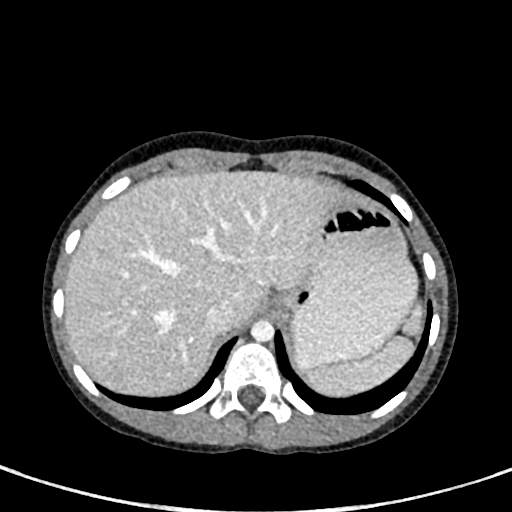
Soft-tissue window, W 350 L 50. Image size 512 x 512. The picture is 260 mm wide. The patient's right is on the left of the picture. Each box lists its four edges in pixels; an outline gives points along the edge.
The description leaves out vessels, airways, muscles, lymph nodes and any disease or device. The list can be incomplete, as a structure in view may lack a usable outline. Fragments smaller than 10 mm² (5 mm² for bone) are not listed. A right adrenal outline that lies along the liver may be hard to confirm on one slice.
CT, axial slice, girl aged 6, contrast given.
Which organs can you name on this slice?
Liver, right lung, vertebral canal, esophagus, left lung, stomach and spleen.
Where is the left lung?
Outline (278, 336) (281, 339) (283, 351) (291, 371) (314, 394) (329, 400) (349, 400) (379, 388) (390, 381) (411, 361) (416, 355) (424, 337) (425, 343) (419, 362) (409, 380) (386, 401) (365, 411) (331, 413) (313, 407) (302, 398) (294, 388) (294, 382) (282, 372) (276, 352); outline (355, 183) (363, 183) (371, 187) (383, 196) (387, 200) (388, 204) (359, 189) (355, 185).
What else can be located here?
- Liver: outline (210, 171) (269, 171) (318, 178) (343, 185) (380, 207) (356, 201) (327, 209) (321, 217) (299, 284) (284, 290) (276, 285) (270, 286) (243, 325) (222, 333) (213, 342) (202, 375) (187, 389) (167, 396) (141, 396) (99, 385) (74, 355) (64, 321) (66, 277) (84, 230) (107, 204) (133, 184) (162, 176)
- Right lung: outline (229, 342) (232, 342) (232, 345) (229, 349) (223, 366) (213, 378) (208, 388) (198, 397) (187, 403) (169, 409) (152, 409) (128, 405) (117, 400) (111, 395) (147, 399) (172, 398) (179, 396) (194, 388) (204, 378) (212, 366) (220, 349)
- Vertebral canal: left=237, top=385, right=264, bottom=411
- Esophagus: left=258, top=292, right=291, bottom=319
- Stomach: outline (348, 203) (374, 207) (397, 223) (407, 246) (406, 256) (418, 280) (415, 302) (406, 319) (375, 353) (358, 361) (320, 365) (303, 372) (298, 367) (294, 352) (291, 305) (314, 252) (324, 215) (331, 208)
- Spleen: outline (396, 336) (408, 339) (413, 344) (414, 349) (396, 371) (371, 387) (355, 393) (331, 396) (316, 390) (306, 377) (306, 373) (314, 368) (342, 366) (364, 360) (379, 352); left=403, top=302, right=422, bottom=334
- Bone: left=53, top=290, right=63, bottom=316; left=65, top=230, right=79, bottom=253; left=74, top=365, right=98, bottom=395; left=103, top=177, right=129, bottom=198; outline (245, 345) (261, 346) (271, 354) (280, 380) (279, 392) (281, 394) (285, 385) (289, 383) (298, 397) (312, 410) (311, 414) (302, 412) (282, 395) (281, 398) (289, 408) (290, 415) (285, 421) (278, 422) (270, 411) (258, 410) (266, 394) (265, 388) (255, 383) (247, 383) (237, 389) (236, 397) (242, 410) (231, 409) (217, 418) (214, 417) (210, 410) (217, 400) (215, 395) (190, 412) (175, 413) (176, 409) (206, 393) (216, 379) (222, 388) (233, 354); left=372, top=392, right=405, bottom=417; left=391, top=195, right=412, bottom=220; left=423, top=253, right=435, bottom=279; left=429, top=315, right=439, bottom=344
- Body surface (skin): outline (185, 131) (210, 131) (255, 139) (318, 135) (343, 140) (386, 163) (419, 201) (437, 228) (451, 260) (457, 288) (457, 327) (451, 354) (438, 384) (421, 408) (400, 427) (372, 443) (341, 453) (281, 455) (235, 451) (208, 456) (186, 455) (159, 449) (115, 431) (93, 416) (69, 389) (48, 349) (42, 318) (44, 270) (56, 232) (87, 188) (115, 159) (149, 140)